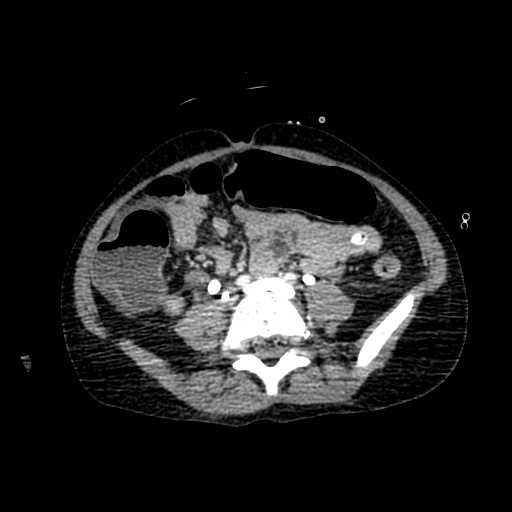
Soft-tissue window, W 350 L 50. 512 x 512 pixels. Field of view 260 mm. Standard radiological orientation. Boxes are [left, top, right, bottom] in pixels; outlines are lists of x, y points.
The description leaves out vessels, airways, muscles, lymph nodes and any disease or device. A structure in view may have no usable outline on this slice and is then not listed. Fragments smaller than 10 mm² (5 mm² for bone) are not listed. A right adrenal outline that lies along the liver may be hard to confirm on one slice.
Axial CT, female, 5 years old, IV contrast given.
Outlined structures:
| Label | Position |
|---|---|
| Large intestine | outline 252,148 342,164 362,173 375,184 379,194 375,215 363,225 345,226 297,211 241,205 223,197 189,194 171,197 160,204 171,230 163,264 167,283 165,297 146,312 126,312 109,304 91,281 90,263 99,237 128,198 157,176; [373, 254, 401, 278] |
| Right kidney | [163, 294, 185, 314] |
| Small intestine | [165, 197, 212, 252]; outline 202,244 217,244 225,246 231,250 231,259 226,271 223,274 218,275 216,273 215,261 210,255 202,254 198,251 198,247; [213, 216, 229, 237]; outline 234,206 266,214 291,214 346,231 374,228 383,243 376,253 349,259 344,265 342,277 335,281 304,271 279,271 260,276 250,270 247,235 |
| Bones | outline 260,292 275,292 290,302 305,325 303,334 286,336 280,333 269,336 255,335 241,340 239,345 226,347 223,343 232,324 235,308 244,298; outline 291,349 296,352 296,356 306,357 309,361 307,364 295,367 285,373 278,380 276,384 277,390 274,394 269,394 267,392 264,381 255,372 248,369 238,370 233,366 234,362 240,359 239,357 244,355 254,355 264,365 272,367 285,353; outline 408,295 412,296 412,305 408,314 390,334 378,350 377,354 367,364 359,364 358,356 363,347 364,342 |
| Skin surface | outline 277,122 307,124 340,138 408,188 443,225 457,252 467,294 467,332 453,370 434,389 404,403 374,411 323,415 297,421 260,421 246,425 175,421 126,411 95,399 74,370 66,349 60,315 64,269 87,220 120,179 167,140 192,130 215,130 242,141 263,126 |